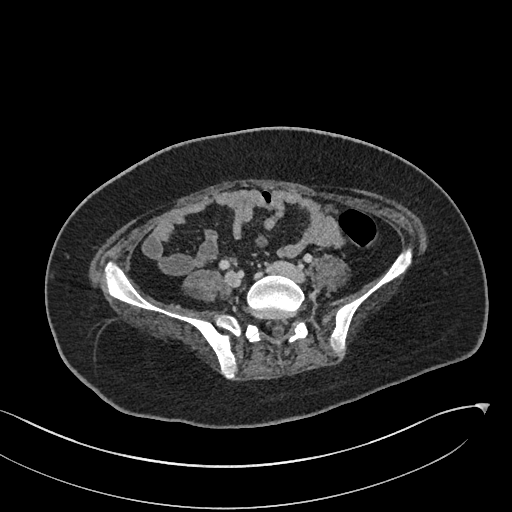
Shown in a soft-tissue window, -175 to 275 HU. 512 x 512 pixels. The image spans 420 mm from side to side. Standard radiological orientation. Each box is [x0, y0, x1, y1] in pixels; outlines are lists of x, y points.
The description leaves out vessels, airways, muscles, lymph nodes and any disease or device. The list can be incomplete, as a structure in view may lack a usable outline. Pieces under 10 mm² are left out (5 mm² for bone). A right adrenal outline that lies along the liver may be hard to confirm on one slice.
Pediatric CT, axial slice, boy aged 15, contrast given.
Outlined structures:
- Small intestine: outline 248,188 290,190 322,204 335,204 338,207 337,224 348,242 338,249 310,244 291,259 280,258 275,251 295,243 308,226 310,212 307,208 286,201 283,215 270,230 266,230 262,225 274,212 255,206 251,220 240,227 241,239 236,240 232,234 234,210 214,202 202,211 187,213 185,222 176,223 169,238 162,242 162,255 165,257 175,253 193,256 204,240 203,228 216,230 219,254 211,263 185,275 172,276 164,273 155,260 141,251 147,236 166,215 217,194; [255, 232, 269, 248]
- Large intestine: [338, 208, 377, 249]
- Bones: outline 110,262 123,273 136,292 151,305 179,316 208,322 219,334 227,336 230,351 235,362 233,376 228,377 223,372 214,349 193,324 161,311 128,303 111,295 106,277 106,267; outline 222,316 232,317 236,321 239,328 239,335 236,335 229,329 217,323 218,319; [246, 325, 259, 341]; [248, 275, 303, 311]; outline 301,322 304,324 307,333 304,337 297,338 291,342 289,339 295,334 294,329; outline 408,251 410,253 410,258 404,270 376,288 357,306 351,316 345,335 344,349 341,352 337,352 332,347 331,340 332,334 336,327 336,314 338,311 345,305 360,298 369,291 389,271 397,259
- Skin surface: outline 268,126 322,130 373,144 410,162 446,192 469,227 485,272 488,310 481,343 471,355 460,361 322,413 273,425 215,429 139,417 116,409 68,368 50,328 44,285 48,260 58,233 91,192 151,154 195,138